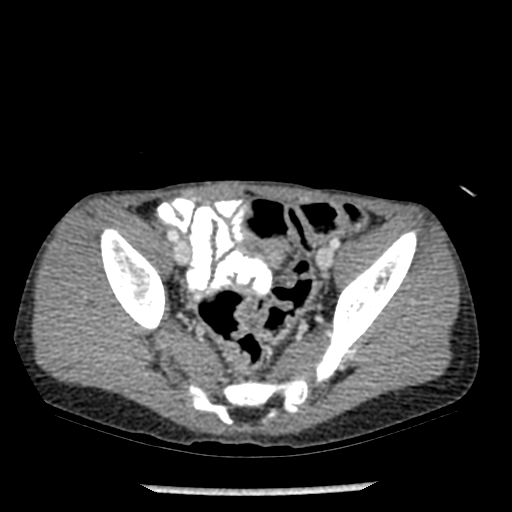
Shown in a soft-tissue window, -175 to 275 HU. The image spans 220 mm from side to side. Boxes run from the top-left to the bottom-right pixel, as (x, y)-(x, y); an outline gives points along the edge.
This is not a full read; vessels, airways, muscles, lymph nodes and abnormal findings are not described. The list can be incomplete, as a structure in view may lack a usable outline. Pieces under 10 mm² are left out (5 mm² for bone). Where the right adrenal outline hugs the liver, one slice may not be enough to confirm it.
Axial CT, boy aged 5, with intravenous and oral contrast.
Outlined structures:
- Small intestine: outline (173, 197) (195, 201) (246, 199) (239, 225) (240, 246) (246, 255) (266, 266) (271, 279) (266, 292) (260, 293) (242, 283) (233, 283) (206, 289) (187, 300) (184, 284) (193, 264) (190, 242) (182, 231) (156, 216) (158, 205)
- Large intestine: outline (257, 195) (304, 201) (351, 200) (364, 210) (367, 225) (359, 234) (334, 234) (314, 247) (311, 260) (316, 275) (323, 283) (322, 290) (296, 320) (288, 336) (270, 349) (272, 359) (269, 368) (253, 381) (239, 384) (194, 313) (192, 304) (198, 297) (223, 288) (239, 287) (262, 296) (272, 288) (274, 277) (270, 267) (243, 249) (241, 227) (248, 200)
- Bones: outline (106, 229) (115, 230) (153, 267) (159, 276) (164, 291) (164, 310) (159, 323) (154, 328) (147, 328) (138, 323) (124, 309) (111, 288) (101, 249) (101, 237); outline (191, 386) (200, 389) (212, 405) (223, 406) (228, 417) (231, 420) (231, 423) (226, 423) (223, 421) (214, 411) (197, 409) (193, 404) (194, 396) (190, 392); outline (296, 380) (303, 380) (305, 382) (307, 386) (307, 394) (301, 403) (294, 405) (297, 409) (295, 411) (289, 411) (286, 408) (286, 396) (282, 388) (275, 390) (262, 403) (251, 405) (246, 403) (241, 405) (233, 403) (227, 398) (224, 392) (228, 386) (232, 385) (258, 383) (279, 386); outline (409, 232) (415, 235) (415, 249) (398, 288) (367, 329) (348, 348) (332, 373) (319, 381) (316, 368) (331, 343) (328, 334) (333, 331) (334, 314) (341, 293) (395, 241)
- Skin surface: outline (210, 180) (290, 183) (318, 190) (404, 200) (431, 212) (457, 252) (473, 301) (479, 353) (476, 372) (467, 390) (449, 405) (409, 421) (352, 439) (305, 448) (171, 443) (78, 417) (49, 402) (24, 363) (15, 327) (30, 268) (52, 228) (76, 203) (99, 192)